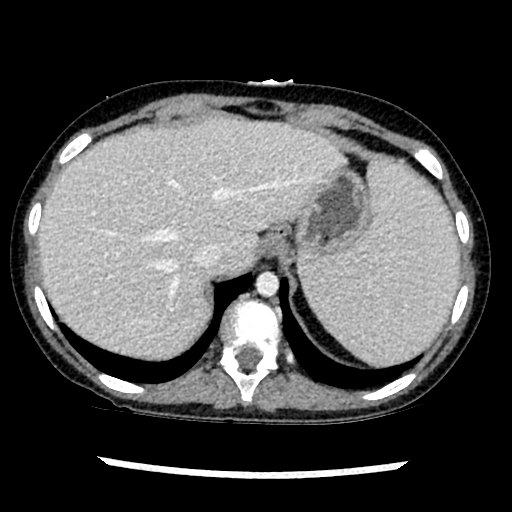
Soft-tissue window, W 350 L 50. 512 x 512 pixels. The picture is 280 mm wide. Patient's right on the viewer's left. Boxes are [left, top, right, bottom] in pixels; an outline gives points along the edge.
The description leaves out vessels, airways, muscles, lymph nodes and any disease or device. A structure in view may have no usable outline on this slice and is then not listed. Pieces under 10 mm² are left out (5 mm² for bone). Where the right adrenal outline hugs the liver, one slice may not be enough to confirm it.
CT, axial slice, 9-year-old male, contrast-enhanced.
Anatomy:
[{"structure": "spinal canal", "location": ["[236, 347, 261, 368]"]},
{"structure": "right lung", "location": ["outline 243,276 249,278 249,284 223,308 217,330 203,352 182,373 164,381 131,381 111,375 89,361 70,342 64,332 64,328 66,328 74,336 108,354 151,364 169,362 189,352 212,325 216,313 218,287 225,282"], "area": "10.2 cm²"},
{"structure": "left lung", "location": ["outline 283,281 286,282 287,286 287,307 289,313 307,341 322,356 340,366 362,372 375,372 396,367 402,367 402,369 388,379 362,387 341,387 317,379 300,362 284,330 284,312 280,303 280,290"], "area": "7.9 cm²"},
{"structure": "esophagus", "location": ["outline 280,223 288,223 291,227 291,232 290,234 284,236 278,241 275,253 272,256 263,257 259,252 262,235 264,231 269,227"], "area": "2.0 cm²"},
{"structure": "liver", "location": ["outline 207,114 240,115 308,129 331,141 347,162 319,178 292,221 272,223 259,233 258,260 253,266 236,275 207,281 208,319 202,331 184,350 168,358 146,359 102,347 75,332 62,320 42,283 37,234 52,186 67,164 108,136 139,126"], "area": "144.2 cm²"},
{"structure": "spleen", "location": ["outline 375,155 392,156 404,162 436,192 453,218 460,248 458,289 441,331 419,354 384,368 364,362 325,329 303,292 297,268 301,255 342,252 365,233 371,221 366,175"], "area": "64.3 cm²"},
{"structure": "stomach", "location": ["outline 339,167 353,170 364,180 369,199 369,222 360,236 341,251 300,253 294,238 297,217 319,180"], "area": "14.8 cm²"},
{"structure": "bones", "location": ["[28, 204, 41, 233]", "outline 37,287 41,290 45,298 52,319 53,327 50,327 48,325 37,306 34,295 34,291", "outline 83,134 86,134 90,138 90,140 73,157 62,163 60,161 60,156 62,152 72,141", "outline 102,375 107,375 128,382 140,387 142,390 136,393 129,393 112,389 108,387 100,379 99,377", "outline 248,302 255,302 268,307 273,312 277,324 274,360 276,367 269,369 258,382 249,401 242,398 240,388 220,362 224,349 231,347 238,338 234,325 238,318 237,308 239,305 242,306 with a hole 247,340 254,342 263,352 263,357 256,367 257,371 248,376 237,370 238,364 232,350 234,346", "outline 410,374 414,375 412,380 405,387 396,392 378,399 367,399 364,397 365,395 375,392 384,386", "outline 420,150 427,150 437,160 442,172 440,178 434,175 415,156", "outline 464,286 467,288 466,302 459,317 456,321 453,322 453,307 458,293", "[455, 212, 469, 242]"]},
{"structure": "skin surface", "location": ["outline 168,80 285,80 344,88 399,106 422,121 443,142 481,208 489,239 491,267 487,298 475,331 452,367 426,394 394,413 345,423 276,425 192,421 143,415 114,405 70,381 48,360 22,317 10,273 12,223 22,190 49,146 83,112 123,90"]}]